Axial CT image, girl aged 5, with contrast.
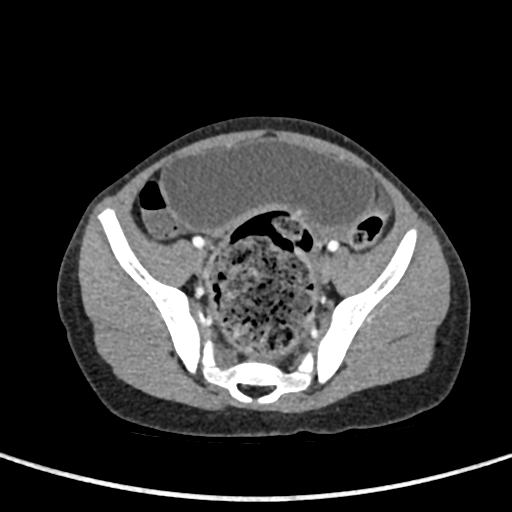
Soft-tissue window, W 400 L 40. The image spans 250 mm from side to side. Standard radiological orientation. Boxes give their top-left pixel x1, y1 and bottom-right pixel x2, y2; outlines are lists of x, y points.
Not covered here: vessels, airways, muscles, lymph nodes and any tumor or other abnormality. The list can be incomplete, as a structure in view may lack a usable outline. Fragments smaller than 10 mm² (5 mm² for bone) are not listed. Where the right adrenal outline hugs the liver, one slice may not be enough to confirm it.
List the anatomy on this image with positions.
[{"structure": "large intestine", "location": ["outline [149, 179, 154, 179, 158, 183, 168, 209, 175, 219, 187, 230, 186, 233, 169, 239, 161, 239, 155, 237, 147, 230, 140, 211, 138, 193, 142, 185]", "x1=338 y1=210 x2=386 y2=248"], "area": "6.8 cm²"},
{"structure": "urinary bladder", "location": ["outline [263, 138, 292, 140, 360, 166, 373, 180, 371, 205, 356, 221, 340, 228, 322, 227, 287, 206, 255, 209, 212, 233, 192, 229, 176, 217, 161, 184, 162, 170, 171, 159]"], "area": "34.9 cm²"},
{"structure": "rectum", "location": ["outline [267, 208, 285, 208, 296, 213, 313, 232, 315, 242, 311, 259, 317, 299, 309, 326, 291, 350, 276, 357, 256, 357, 237, 350, 219, 329, 208, 302, 205, 269, 212, 252, 234, 225, 246, 216]"], "area": "31.9 cm²"},
{"structure": "bones", "location": ["outline [106, 209, 113, 210, 124, 237, 141, 266, 156, 281, 174, 287, 185, 295, 189, 314, 195, 322, 199, 336, 199, 357, 194, 371, 187, 368, 176, 351, 170, 332, 155, 302, 116, 258, 98, 217]", "outline [208, 341, 211, 343, 213, 366, 221, 372, 243, 363, 255, 362, 273, 366, 284, 376, 290, 375, 300, 371, 299, 367, 303, 360, 310, 354, 313, 363, 312, 369, 308, 373, 309, 383, 303, 389, 281, 394, 272, 402, 261, 403, 258, 400, 272, 393, 277, 388, 275, 384, 238, 382, 235, 385, 236, 388, 251, 399, 249, 402, 241, 401, 235, 398, 227, 388, 206, 378, 204, 374, 205, 366, 202, 360, 204, 348]", "outline [412, 229, 416, 234, 415, 243, 402, 276, 369, 311, 356, 330, 336, 370, 321, 382, 317, 368, 318, 349, 331, 325, 334, 310, 346, 298, 366, 290, 382, 274, 404, 236]"]},
{"structure": "skin surface", "location": ["outline [247, 116, 308, 120, 352, 139, 420, 199, 449, 238, 469, 284, 469, 336, 455, 384, 432, 409, 394, 424, 333, 434, 200, 437, 157, 431, 125, 421, 107, 409, 88, 384, 70, 349, 57, 305, 57, 281, 62, 259, 84, 212, 105, 188, 173, 140, 215, 122]"]}]